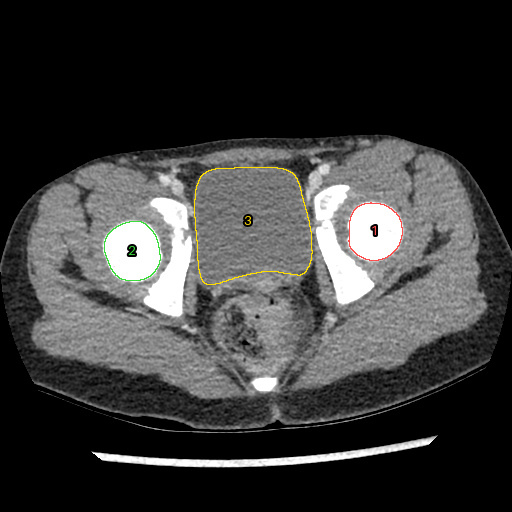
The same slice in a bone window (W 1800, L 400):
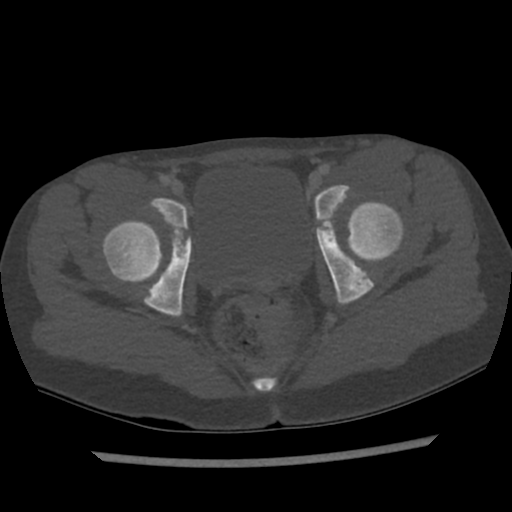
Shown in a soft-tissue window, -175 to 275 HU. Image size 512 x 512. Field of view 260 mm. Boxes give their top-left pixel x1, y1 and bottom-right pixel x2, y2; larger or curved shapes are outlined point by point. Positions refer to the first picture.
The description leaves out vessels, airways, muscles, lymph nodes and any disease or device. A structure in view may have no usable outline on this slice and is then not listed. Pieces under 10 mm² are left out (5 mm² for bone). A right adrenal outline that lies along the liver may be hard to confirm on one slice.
Transverse CT slice, female aged 10, with intravenous contrast.
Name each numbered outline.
1: left femoral head
2: right femoral head
3: urinary bladder
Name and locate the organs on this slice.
Right femoral head: outline [129, 221, 145, 223, 155, 234, 159, 247, 160, 260, 157, 268, 150, 276, 140, 280, 125, 280, 115, 275, 104, 252, 104, 241, 107, 234, 116, 226]. Urinary bladder at outline [234, 167, 283, 168, 297, 178, 311, 231, 311, 260, 304, 273, 262, 271, 215, 284, 202, 281, 194, 217, 196, 185, 208, 170]. The rectum is at outline [247, 293, 280, 295, 291, 300, 299, 310, 301, 333, 297, 350, 291, 363, 277, 375, 251, 373, 226, 353, 212, 336, 210, 324, 217, 308, 231, 298]. The uterus and cervix are at x1=231 y1=273 x2=299 y2=291. Left femoral head at outline [370, 202, 384, 204, 391, 208, 399, 216, 402, 227, 402, 235, 397, 248, 387, 257, 378, 260, 369, 260, 357, 255, 350, 248, 348, 241, 349, 220, 353, 210, 361, 204]. Other bones: outline [158, 197, 179, 202, 187, 210, 188, 227, 182, 229, 182, 241, 189, 236, 192, 249, 183, 284, 182, 312, 178, 316, 158, 311, 147, 305, 143, 300, 149, 294, 148, 288, 158, 279, 171, 257, 173, 227, 150, 205, 150, 202]; x1=252 y1=377 x2=276 y2=391; outline [340, 184, 348, 186, 349, 189, 343, 202, 330, 218, 337, 242, 342, 251, 367, 273, 374, 284, 371, 289, 357, 299, 343, 304, 339, 303, 336, 298, 330, 272, 318, 245, 316, 228, 322, 223, 316, 219, 314, 207, 314, 198, 317, 194, 324, 189]. Skin surface: outline [359, 134, 402, 138, 435, 148, 456, 159, 473, 177, 510, 239, 510, 300, 493, 348, 476, 371, 439, 391, 374, 415, 326, 425, 273, 426, 230, 433, 198, 431, 168, 421, 104, 411, 46, 389, 32, 377, 1, 300, 0, 257, 1, 244, 19, 211, 44, 185, 86, 162, 123, 152, 239, 138, 319, 138].